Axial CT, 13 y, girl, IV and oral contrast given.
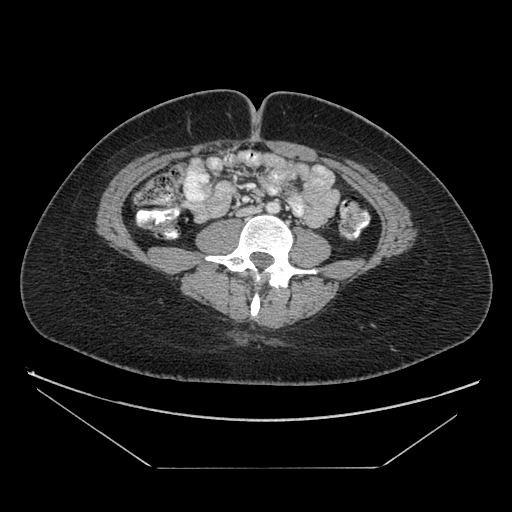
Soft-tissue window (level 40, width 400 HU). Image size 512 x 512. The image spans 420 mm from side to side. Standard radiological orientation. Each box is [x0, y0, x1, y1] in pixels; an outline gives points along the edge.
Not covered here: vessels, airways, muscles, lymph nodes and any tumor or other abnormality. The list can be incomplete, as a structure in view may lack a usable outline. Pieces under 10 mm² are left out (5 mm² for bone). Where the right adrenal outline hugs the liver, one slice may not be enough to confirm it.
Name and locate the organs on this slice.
Small intestine at outline 244,149 271,152 288,160 321,164 330,169 335,174 331,187 340,192 332,217 318,227 309,227 292,213 285,197 261,191 258,176 267,170 264,166 253,168 242,163 234,170 225,167 219,176 211,176 212,184 228,180 235,186 227,212 221,217 195,223 191,212 183,205 182,188 188,162 195,156 202,159 217,156 221,159 227,153 234,154. Large intestine: outline 174,164 183,165 184,176 180,189 179,232 176,238 168,240 155,237 138,225 135,219 135,196 145,182 153,176 165,172; [339, 195, 370, 239]. The skeleton is at outline 263,215 277,218 289,230 292,242 288,251 288,263 296,269 315,270 315,273 295,273 288,279 285,287 279,284 276,287 269,282 271,273 266,270 274,259 265,251 253,251 249,255 249,259 255,270 246,268 241,272 231,270 223,263 206,259 207,256 230,254 238,246 240,234 248,221; [251, 295, 259, 315]. Outer skin contour: outline 216,89 240,92 254,102 275,92 315,96 366,118 411,151 453,196 487,257 491,271 491,300 479,328 458,346 406,369 357,383 325,387 256,387 153,379 105,365 42,336 30,323 22,305 20,272 32,233 60,185 98,141 129,118 167,100.